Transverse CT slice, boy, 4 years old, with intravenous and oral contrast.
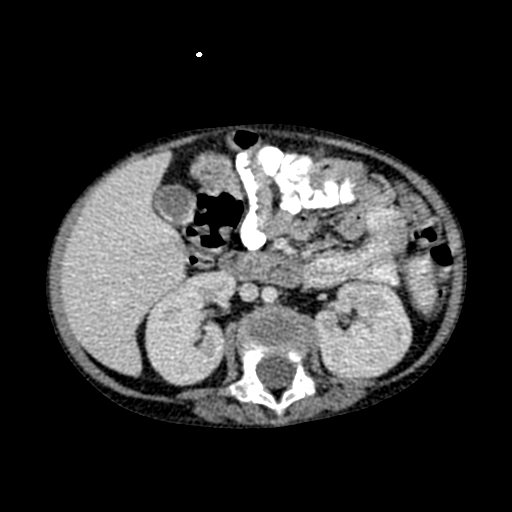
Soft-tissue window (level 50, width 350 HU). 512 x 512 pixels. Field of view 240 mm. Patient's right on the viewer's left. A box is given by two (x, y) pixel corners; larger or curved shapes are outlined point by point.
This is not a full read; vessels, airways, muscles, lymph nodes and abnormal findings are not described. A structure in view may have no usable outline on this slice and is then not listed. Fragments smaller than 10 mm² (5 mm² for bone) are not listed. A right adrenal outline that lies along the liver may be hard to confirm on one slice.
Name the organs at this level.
Liver, right kidney, gallbladder, large intestine, duodenum, small intestine, pancreas, left kidney and spleen.
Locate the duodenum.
Outline (230, 251) (238, 251) (241, 254) (241, 266) (244, 270) (252, 274) (259, 274) (267, 271) (271, 266) (270, 257) (272, 254) (277, 254) (291, 262) (297, 262) (301, 265) (303, 270) (301, 284) (298, 288) (289, 288) (264, 281) (238, 280) (218, 265) (220, 257).
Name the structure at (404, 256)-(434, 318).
Spleen.
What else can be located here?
- Liver: outline (167, 150) (171, 158) (153, 192) (151, 208) (181, 237) (184, 277) (163, 294) (139, 322) (136, 340) (141, 372) (134, 376) (98, 360) (75, 336) (62, 298) (61, 265) (74, 224) (93, 192) (128, 164)
- Right kidney: outline (219, 270) (233, 277) (235, 291) (223, 303) (206, 305) (202, 309) (206, 317) (200, 324) (203, 326) (214, 321) (220, 326) (223, 334) (221, 360) (200, 381) (185, 386) (174, 385) (154, 368) (146, 352) (148, 315) (160, 300) (189, 278)
- Gallbladder: (154, 183)-(194, 226)
- Large intestine: outline (205, 149) (221, 152) (231, 159) (243, 194) (245, 214) (238, 229) (229, 235) (229, 248) (215, 256) (213, 267) (199, 270) (187, 266) (182, 228) (194, 213) (194, 194) (201, 186) (192, 177) (189, 168) (194, 157); (224, 128)-(260, 151); outline (396, 178) (404, 180) (420, 194) (431, 212) (440, 221) (447, 243) (453, 252) (454, 259) (445, 296) (441, 309) (436, 315) (434, 314) (437, 287) (436, 266) (426, 249) (414, 249) (411, 245) (408, 219) (400, 204) (399, 195) (394, 185)
- Small intestine: outline (260, 142) (283, 152) (310, 156) (315, 162) (322, 158) (359, 161) (371, 173) (379, 173) (389, 181) (395, 192) (394, 204) (401, 210) (408, 231) (407, 253) (397, 260) (399, 287) (356, 277) (325, 289) (306, 287) (303, 284) (304, 265) (309, 260) (322, 253) (356, 248) (365, 239) (364, 236) (356, 241) (344, 239) (331, 225) (321, 227) (307, 241) (278, 236) (260, 248) (245, 247) (239, 231) (249, 212) (249, 205) (236, 168) (236, 156)
- Pancreas: (242, 251)-(269, 272)
- Left kidney: outline (351, 281) (374, 282) (391, 289) (412, 331) (411, 342) (402, 358) (374, 377) (337, 377) (327, 369) (322, 359) (321, 332) (315, 316) (323, 309) (333, 311) (338, 303) (337, 291)
- Bones: outline (255, 347) (261, 347) (262, 349) (262, 355) (255, 365) (255, 373) (262, 385) (262, 389) (272, 397) (276, 404) (279, 404) (282, 401) (284, 394) (292, 388) (298, 366) (301, 367) (303, 373) (311, 380) (313, 392) (310, 394) (306, 393) (302, 397) (293, 400) (279, 412) (275, 408) (264, 403) (258, 403) (251, 400) (243, 401) (239, 399) (231, 392) (230, 386) (235, 385) (243, 378) (245, 353) (254, 350)
- Skin surface: outline (270, 123) (308, 126) (361, 140) (409, 164) (436, 186) (459, 222) (465, 252) (465, 294) (451, 336) (433, 364) (400, 392) (369, 407) (326, 419) (282, 427) (226, 429) (169, 423) (118, 405) (97, 390) (74, 366) (50, 320) (45, 289) (46, 267) (52, 240) (63, 216) (95, 176) (120, 156) (146, 142) (197, 128) (248, 128)